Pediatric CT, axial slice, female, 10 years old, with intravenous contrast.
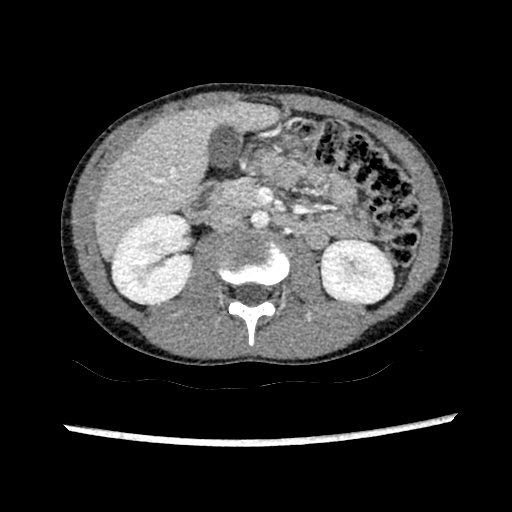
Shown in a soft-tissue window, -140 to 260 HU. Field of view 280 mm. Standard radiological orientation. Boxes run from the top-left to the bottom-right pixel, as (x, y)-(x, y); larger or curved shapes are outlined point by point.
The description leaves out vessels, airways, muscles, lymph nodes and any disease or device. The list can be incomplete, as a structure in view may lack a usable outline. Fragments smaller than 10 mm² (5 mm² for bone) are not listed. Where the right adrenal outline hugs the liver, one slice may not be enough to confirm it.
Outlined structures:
Spinal canal: outline (247, 282) (260, 284) (267, 289) (267, 297) (256, 306) (248, 306) (239, 301) (236, 297) (237, 287)
Liver: outline (228, 101) (272, 106) (281, 115) (276, 122) (254, 129) (240, 129) (228, 122) (213, 125) (206, 136) (205, 166) (183, 203) (175, 210) (157, 211) (141, 217) (120, 237) (110, 259) (106, 260) (96, 240) (95, 209) (104, 178) (115, 161) (156, 121) (190, 108); about 33.2 cm² on this slice
Gallbladder: outline (223, 123) (232, 125) (242, 134) (242, 146) (239, 156) (235, 163) (228, 168) (219, 168) (212, 165) (209, 162) (207, 156) (208, 135) (215, 126); about 4.0 cm² on this slice
Pancreas: outline (241, 180) (254, 180) (258, 184) (258, 188) (255, 194) (257, 204) (253, 208) (239, 207) (231, 203) (224, 196) (224, 190) (227, 185) (232, 182); about 2.4 cm² on this slice
Duodenum: outline (211, 180) (231, 180) (223, 187) (222, 190) (224, 203) (200, 220) (191, 222) (184, 215) (182, 211) (182, 206) (197, 186); (270, 213)-(288, 226); about 4.4 cm² on this slice
Small intestine: outline (260, 137) (273, 137) (284, 150) (302, 153) (316, 164) (351, 180) (371, 219) (373, 239) (337, 237) (321, 249) (313, 250) (304, 237) (290, 228) (289, 215) (320, 215) (338, 206) (308, 186) (278, 189) (246, 171) (241, 166) (242, 154) (252, 140); about 19.3 cm² on this slice
Large intestine: outline (332, 117) (343, 120) (354, 130) (365, 132) (385, 147) (391, 161) (400, 165) (415, 183) (415, 195) (421, 208) (421, 235) (415, 259) (408, 267) (392, 263) (386, 255) (375, 236) (374, 222) (364, 206) (367, 195) (349, 177) (316, 162) (305, 152) (283, 147) (283, 135) (296, 123); about 25.8 cm² on this slice
Right kidney: outline (161, 213) (182, 217) (189, 228) (182, 239) (163, 248) (163, 255) (168, 258) (174, 254) (185, 254) (191, 258) (191, 266) (184, 286) (175, 296) (158, 303) (143, 304) (128, 298) (116, 287) (112, 277) (112, 259) (119, 242) (136, 223); about 16.3 cm² on this slice
Left kidney: outline (342, 239) (368, 242) (378, 248) (389, 262) (393, 270) (393, 284) (389, 292) (378, 301) (367, 304) (353, 303) (338, 299) (325, 290) (321, 275) (322, 256) (329, 244); about 11.6 cm² on this slice
Skeleton: outline (271, 243) (285, 255) (289, 263) (287, 274) (278, 282) (270, 285) (255, 281) (245, 281) (235, 284) (225, 280) (220, 274) (220, 270) (226, 269) (230, 272) (236, 273) (242, 270) (245, 266) (267, 265) (267, 262) (272, 255) (270, 252) (270, 249) (272, 247) (270, 244); outline (235, 301) (248, 307) (255, 307) (264, 302) (269, 302) (274, 307) (274, 312) (270, 316) (261, 315) (257, 319) (254, 328) (253, 344) (251, 345) (249, 343) (248, 329) (245, 320) (237, 314) (231, 314) (229, 312) (229, 305)
Outer skin contour: outline (218, 82) (287, 84) (324, 90) (385, 116) (407, 131) (426, 151) (443, 180) (449, 199) (451, 249) (439, 287) (405, 326) (365, 349) (319, 363) (281, 365) (246, 361) (191, 365) (154, 357) (122, 343) (86, 310) (70, 283) (60, 235) (64, 196) (78, 162) (91, 144) (130, 110) (178, 90)